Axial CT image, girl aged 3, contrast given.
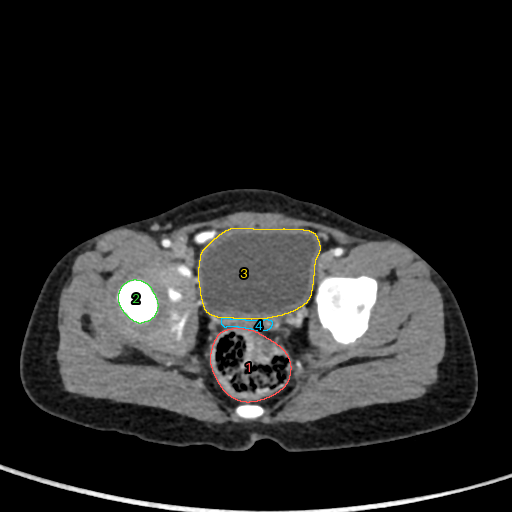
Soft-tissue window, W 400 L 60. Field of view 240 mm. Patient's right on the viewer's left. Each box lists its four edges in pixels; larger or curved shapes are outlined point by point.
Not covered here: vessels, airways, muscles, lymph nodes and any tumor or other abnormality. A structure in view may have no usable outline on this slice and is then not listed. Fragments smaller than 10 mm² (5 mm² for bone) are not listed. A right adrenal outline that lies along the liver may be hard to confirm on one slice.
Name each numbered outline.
1: rectum
2: head of the right femur
3: bladder
4: uterus with cervix
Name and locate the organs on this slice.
Large bowel: left=194, top=229, right=217, bottom=245
Bladder: outline (230, 228) (303, 229) (315, 233) (320, 250) (307, 302) (293, 311) (267, 318) (217, 317) (206, 312) (198, 281) (200, 254) (214, 238)
Rectum: outline (232, 328) (258, 332) (285, 351) (291, 369) (289, 379) (282, 389) (264, 399) (249, 402) (237, 400) (222, 389) (212, 371) (210, 353) (217, 335)
Uterus with cervix: left=221, top=318, right=272, bottom=330
Head of the right femur: left=118, top=279, right=158, bottom=323
Remaining bones: left=168, top=289, right=180, bottom=300; left=173, top=318, right=184, bottom=336; left=178, top=266, right=190, bottom=276; left=237, top=405, right=263, bottom=417; outline (361, 276) (371, 278) (376, 282) (375, 301) (369, 310) (366, 330) (354, 341) (342, 343) (337, 341) (320, 321) (316, 300) (319, 287) (327, 278) (358, 278)
Body surface (skin): outline (238, 188) (269, 190) (316, 204) (386, 234) (418, 254) (449, 287) (469, 333) (477, 368) (477, 391) (467, 413) (456, 423) (438, 431) (396, 443) (337, 453) (298, 455) (266, 443) (242, 451) (222, 451) (205, 446) (161, 447) (120, 433) (81, 427) (42, 410) (29, 397) (22, 383) (20, 354) (34, 305) (52, 269) (73, 248) (107, 230) (154, 216) (207, 194)